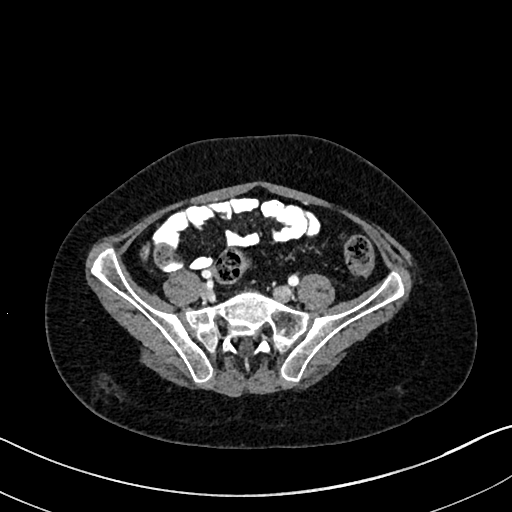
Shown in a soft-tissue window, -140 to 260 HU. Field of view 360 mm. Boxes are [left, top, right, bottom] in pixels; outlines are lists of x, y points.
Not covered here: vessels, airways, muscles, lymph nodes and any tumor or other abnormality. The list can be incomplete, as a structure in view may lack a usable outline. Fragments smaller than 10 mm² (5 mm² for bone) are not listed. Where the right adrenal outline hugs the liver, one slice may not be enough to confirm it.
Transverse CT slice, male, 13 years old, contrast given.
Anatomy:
Small bowel: outline 240,198 254,198 263,203 276,199 285,205 293,204 311,212 317,218 320,229 309,236 304,233 299,238 274,240 271,236 271,228 279,230 284,226 283,224 272,215 264,216 261,209 256,206 251,211 234,212 229,219 210,218 203,223 201,229 191,224 186,226 178,234 175,247 166,242 154,243 152,239 155,231 174,213 190,206; outline 202,256 212,258 212,263 207,267 196,269 190,269 186,267 181,267 170,271 163,271 161,269 162,267 177,261 182,261 189,265 196,258; [225, 229, 258, 246]
Large bowel: [139, 240, 174, 265]; [211, 246, 251, 284]; [339, 233, 374, 277]
Bone: outline 109,248 112,249 121,272 133,292 152,308 173,314 179,320 189,338 202,351 211,367 211,375 208,379 196,381 183,358 160,329 137,307 92,273 92,266 98,256; outline 244,293 259,294 292,310 307,314 305,330 289,345 285,344 280,349 274,340 271,324 264,321 251,334 237,334 229,338 235,352 224,349 223,342 226,337 224,335 217,339 211,351 199,339 197,328 190,324 186,313 212,308; [255, 340, 269, 352]; outline 393,272 401,279 402,295 340,328 309,359 296,381 288,380 282,375 282,367 287,358 305,339 316,318 340,314 354,308 372,295
Body surface (skin): outline 274,134 314,136 351,150 392,179 439,228 455,255 475,314 477,343 465,381 450,399 434,411 387,433 344,445 285,449 195,447 151,439 96,415 61,378 46,339 46,291 54,260 65,237 97,202 177,148 213,138